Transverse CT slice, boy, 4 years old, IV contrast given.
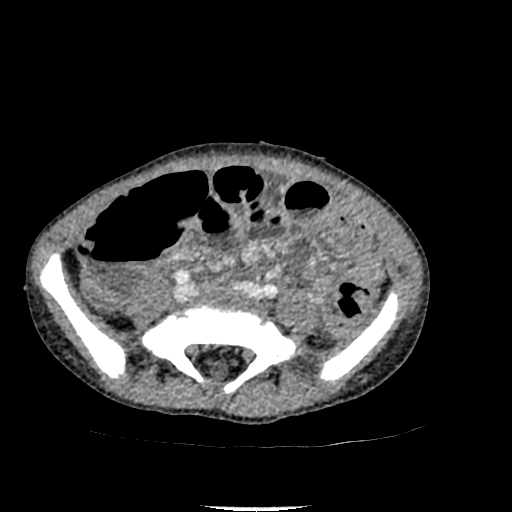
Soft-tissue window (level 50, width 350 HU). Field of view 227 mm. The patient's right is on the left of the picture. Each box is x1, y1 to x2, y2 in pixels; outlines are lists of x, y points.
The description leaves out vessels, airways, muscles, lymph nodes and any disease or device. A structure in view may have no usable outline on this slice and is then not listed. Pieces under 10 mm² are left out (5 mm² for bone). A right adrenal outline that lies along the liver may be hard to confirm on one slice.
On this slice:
- Small intestine: outline [234, 163, 258, 164, 314, 179, 353, 199, 373, 222, 381, 241, 382, 260, 348, 267, 336, 277, 323, 299, 305, 288, 284, 287, 272, 281, 259, 283, 240, 279, 222, 289, 204, 289, 184, 269, 168, 276, 156, 275, 154, 270, 181, 244, 210, 197, 214, 189, 212, 169]
- Large intestine: outline [185, 168, 205, 170, 212, 185, 182, 239, 150, 272, 123, 308, 110, 314, 95, 310, 85, 299, 81, 288, 81, 266, 75, 251, 81, 233, 93, 217, 123, 191, 154, 176]; outline [363, 264, 373, 264, 383, 269, 383, 280, 379, 294, 364, 319, 347, 334, 335, 338, 328, 332, 323, 321, 330, 293, 335, 282, 344, 272]
- Skeleton: outline [54, 254, 59, 256, 63, 280, 75, 304, 92, 324, 123, 350, 123, 372, 119, 373, 117, 377, 111, 377, 99, 367, 62, 307, 42, 285, 40, 280, 41, 273]; outline [203, 306, 221, 312, 249, 313, 256, 316, 261, 325, 271, 322, 284, 337, 293, 342, 293, 353, 227, 393, 224, 387, 241, 375, 256, 358, 252, 349, 222, 343, 192, 343, 186, 346, 184, 355, 201, 376, 202, 381, 198, 381, 144, 345, 143, 336, 169, 316, 186, 318, 187, 310]; outline [392, 293, 396, 295, 397, 309, 395, 318, 389, 328, 363, 357, 344, 374, 336, 379, 324, 379, 321, 377, 324, 364, 349, 346, 372, 323]
- Outer skin contour: outline [248, 142, 288, 146, 326, 160, 375, 191, 407, 223, 423, 250, 429, 273, 425, 317, 411, 352, 388, 378, 359, 397, 264, 424, 159, 413, 131, 407, 99, 393, 53, 355, 34, 325, 26, 298, 25, 273, 36, 238, 50, 221, 85, 195, 163, 156, 200, 144]